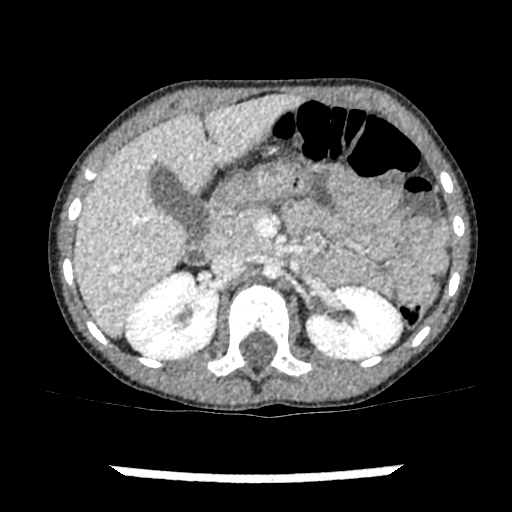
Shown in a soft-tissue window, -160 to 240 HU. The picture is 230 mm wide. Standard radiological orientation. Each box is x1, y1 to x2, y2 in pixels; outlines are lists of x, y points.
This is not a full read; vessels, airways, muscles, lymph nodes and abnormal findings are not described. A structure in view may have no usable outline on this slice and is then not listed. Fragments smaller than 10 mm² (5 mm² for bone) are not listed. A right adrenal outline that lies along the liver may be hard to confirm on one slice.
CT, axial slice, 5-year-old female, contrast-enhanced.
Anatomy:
- Liver: outline [277, 94, 306, 99, 296, 107, 282, 110, 266, 138, 249, 153, 217, 165, 200, 193, 189, 191, 175, 169, 164, 159, 156, 158, 150, 163, 145, 175, 147, 197, 158, 211, 182, 228, 186, 238, 174, 268, 133, 299, 121, 335, 116, 339, 107, 335, 82, 297, 74, 264, 82, 207, 100, 173, 125, 145, 163, 122]
- Right kidney: outline [177, 272, 189, 273, 197, 288, 217, 292, 214, 334, 205, 347, 192, 355, 171, 360, 153, 359, 136, 351, 128, 342, 128, 316, 140, 296]
- Gallbladder: outline [157, 160, 169, 166, 182, 187, 188, 193, 197, 196, 209, 211, 209, 230, 201, 239, 194, 243, 186, 243, 188, 235, 185, 228, 170, 215, 159, 209, 149, 196, 148, 172, 152, 164]
- Duodenum: x1=182 y1=239 x2=215 y2=265; x1=209 y1=202 x2=228 y2=218
- Pancreas: x1=208 y1=207 x2=271 y2=255
- Stomach: outline [278, 156, 290, 158, 302, 168, 308, 184, 307, 190, 302, 196, 278, 204, 259, 205, 237, 211, 231, 211, 226, 203, 211, 199, 221, 180, 250, 167, 269, 162]
- Spinal canal: x1=239 y1=330 x2=277 y2=366
- Large intestine: outline [312, 99, 333, 106, 362, 108, 385, 118, 417, 144, 421, 151, 419, 167, 411, 173, 393, 168, 377, 177, 364, 178, 343, 163, 302, 163, 294, 144, 275, 138, 271, 128, 282, 113]; x1=397 y1=301 x2=429 y2=330; x1=433 y1=272 x2=445 y2=286
- Small intestine: outline [310, 165, 345, 166, 365, 181, 381, 178, 395, 170, 404, 174, 418, 172, 428, 177, 449, 236, 448, 267, 445, 271, 436, 270, 430, 274, 439, 288, 432, 304, 412, 299, 394, 303, 359, 282, 332, 288, 300, 264, 300, 256, 304, 253, 336, 254, 349, 245, 362, 256, 367, 256, 372, 249, 370, 246, 362, 247, 350, 236, 341, 241, 331, 241, 320, 229, 300, 237, 286, 231, 280, 208, 301, 199, 308, 192, 310, 182, 304, 168]
- Left kidney: outline [348, 285, 364, 286, 379, 294, 395, 308, 402, 321, 402, 330, 397, 341, 367, 359, 341, 360, 326, 356, 313, 346, 307, 334, 306, 319, 311, 314, 347, 325, 356, 320, 354, 309, 334, 295, 334, 290]
- Skeleton: x1=63 y1=259 x2=72 y2=284; x1=68 y1=198 x2=81 y2=220; x1=85 y1=170 x2=95 y2=179; x1=87 y1=321 x2=106 y2=344; x1=139 y1=357 x2=160 y2=367; outline [252, 288, 268, 289, 283, 300, 288, 316, 289, 352, 297, 360, 310, 365, 311, 368, 305, 373, 291, 375, 273, 366, 271, 363, 277, 352, 277, 342, 272, 335, 258, 326, 255, 326, 238, 344, 244, 361, 242, 366, 225, 375, 217, 375, 208, 368, 209, 362, 218, 360, 227, 353, 231, 305, 240, 294]; x1=361 y1=356 x2=380 y2=367; x1=412 y1=326 x2=429 y2=346; x1=440 y1=172 x2=452 y2=192; x1=448 y1=272 x2=459 y2=295; x1=453 y1=216 x2=464 y2=236
- Outer skin contour: outline [314, 78, 365, 79, 395, 90, 425, 116, 455, 160, 471, 194, 477, 226, 473, 278, 457, 318, 439, 343, 403, 376, 377, 395, 350, 405, 271, 407, 240, 413, 214, 413, 150, 395, 122, 382, 101, 366, 75, 338, 59, 308, 50, 278, 50, 220, 60, 188, 73, 164, 100, 131, 121, 112, 147, 94, 170, 84, 200, 79]